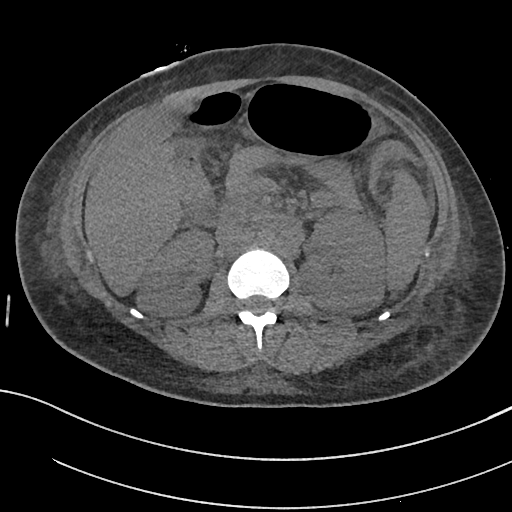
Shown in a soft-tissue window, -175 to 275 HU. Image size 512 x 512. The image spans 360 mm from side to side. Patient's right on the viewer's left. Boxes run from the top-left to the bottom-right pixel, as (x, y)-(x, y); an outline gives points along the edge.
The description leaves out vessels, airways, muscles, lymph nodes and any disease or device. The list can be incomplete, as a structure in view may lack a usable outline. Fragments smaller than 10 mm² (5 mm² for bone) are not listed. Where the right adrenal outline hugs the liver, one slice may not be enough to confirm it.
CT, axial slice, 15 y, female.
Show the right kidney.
Outline (193, 229) (208, 232) (215, 244) (214, 268) (200, 287) (201, 299) (198, 306) (188, 315) (153, 316) (144, 313) (136, 302) (136, 291) (142, 274) (171, 240).
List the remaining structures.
Liver: outline (196, 98) (198, 100) (173, 125) (170, 136) (178, 202) (175, 228) (140, 272) (133, 291) (118, 295) (110, 289) (98, 267) (84, 224) (86, 195) (94, 169) (105, 147) (129, 125) (160, 108)
Large intestine: outline (224, 91) (237, 92) (243, 96) (241, 111) (234, 120) (206, 132) (200, 159) (215, 194) (216, 222) (210, 227) (192, 223) (179, 228) (180, 198) (173, 163) (173, 131) (204, 95); outline (384, 140) (402, 140) (406, 142) (412, 150) (420, 155) (423, 159) (423, 164) (420, 168) (414, 166) (406, 159) (401, 158) (392, 159) (384, 165) (379, 179) (379, 188) (389, 197) (388, 204) (385, 209) (375, 201) (369, 185) (370, 156) (373, 149); outline (373, 109) (379, 113) (391, 126) (395, 128) (393, 132) (379, 135) (373, 134) (375, 129) (375, 116)
Small intestine: outline (255, 146) (264, 146) (281, 154) (303, 158) (348, 160) (363, 210) (313, 208) (309, 203) (309, 193) (321, 188) (322, 184) (294, 163) (268, 164) (261, 170) (264, 175) (279, 183) (283, 189) (280, 194) (260, 194) (257, 197) (258, 207) (252, 210) (228, 206) (225, 201) (225, 186) (230, 158) (235, 152)
Stomach: outline (271, 81) (290, 82) (357, 100) (368, 109) (373, 119) (369, 138) (354, 151) (329, 157) (293, 154) (270, 147) (250, 130) (246, 107) (253, 90)
Spinal canal: (247, 296)-(269, 313)
Left kidney: outline (329, 212) (346, 212) (367, 218) (382, 234) (386, 274) (384, 298) (368, 313) (358, 316) (330, 313) (314, 305) (302, 288) (299, 272) (306, 261) (304, 243) (312, 235) (316, 221)
Spleen: outline (396, 163) (409, 172) (421, 192) (426, 207) (426, 229) (419, 260) (411, 280) (400, 295) (393, 295) (388, 284) (385, 228)
Skeleton: (88, 253)-(92, 261); (130, 309)-(142, 317); (228, 249)-(289, 298); outline (242, 311) (249, 311) (255, 316) (260, 316) (267, 311) (270, 311) (276, 316) (276, 319) (272, 324) (266, 324) (262, 328) (260, 348) (257, 345) (256, 332) (253, 326) (244, 323) (239, 316) (239, 313); (380, 312)-(389, 319); (426, 251)-(429, 255)
Outer skin contour: outline (258, 44) (301, 44) (326, 48) (388, 76) (437, 117) (481, 181) (505, 250) (503, 292) (495, 318) (481, 342) (456, 369) (436, 383) (402, 397) (341, 407) (203, 405) (141, 389) (79, 359) (50, 336) (31, 307) (18, 269) (16, 218) (28, 180) (48, 149) (83, 114) (125, 84) (152, 76) (210, 50)